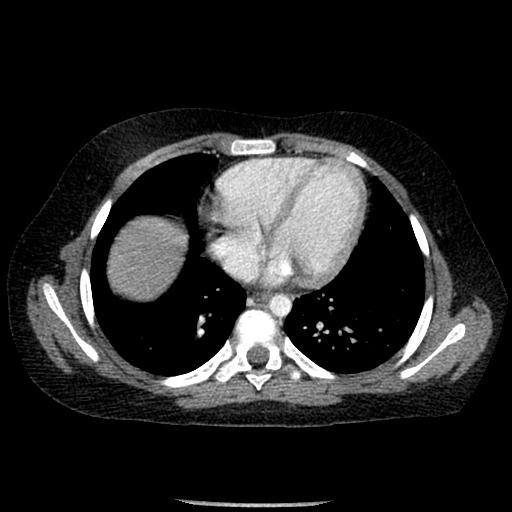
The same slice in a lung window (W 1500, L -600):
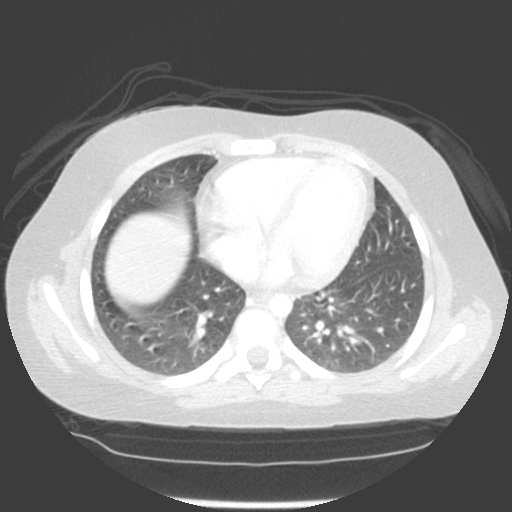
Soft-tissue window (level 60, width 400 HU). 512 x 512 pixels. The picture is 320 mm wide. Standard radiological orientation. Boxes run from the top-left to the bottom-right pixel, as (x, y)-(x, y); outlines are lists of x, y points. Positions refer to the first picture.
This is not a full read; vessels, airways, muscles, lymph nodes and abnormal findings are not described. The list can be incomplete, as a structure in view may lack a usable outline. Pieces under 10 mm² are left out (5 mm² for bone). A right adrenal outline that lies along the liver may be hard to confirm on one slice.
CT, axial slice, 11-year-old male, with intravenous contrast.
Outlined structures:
Right lung: outline (191, 154) (206, 154) (216, 160) (193, 198) (199, 236) (197, 256) (237, 284) (245, 293) (245, 299) (225, 340) (208, 359) (188, 371) (166, 375) (129, 361) (104, 332) (94, 307) (92, 256) (110, 211) (126, 191) (149, 170) with a hole (179, 201) (188, 211) (192, 232) (192, 249) (184, 271) (162, 299) (146, 306) (136, 306) (131, 312) (124, 310) (109, 293) (103, 275) (105, 254) (113, 234) (131, 215) (142, 211) (165, 211) with a hole (208, 310) (214, 314) (206, 321) (206, 333) (198, 341) (204, 350) (198, 349) (194, 356) (195, 347) (189, 342) (197, 315); about 58.7 cm² on this slice
Liver: outline (139, 215) (173, 218) (181, 222) (187, 232) (187, 250) (177, 275) (158, 297) (150, 301) (138, 301) (115, 292) (107, 278) (108, 255) (116, 234) (129, 219); about 21.7 cm² on this slice
Heart: outline (276, 156) (338, 158) (352, 164) (364, 181) (365, 211) (355, 242) (340, 270) (318, 287) (281, 289) (237, 281) (215, 260) (208, 242) (206, 209) (212, 187) (220, 174) (245, 159); about 70.8 cm² on this slice
Spinal canal: (248, 348)-(267, 363)
Esophagus: (253, 292)-(270, 304)
Left lung: outline (375, 180) (385, 187) (411, 227) (421, 254) (423, 301) (411, 332) (386, 359) (368, 369) (335, 371) (320, 365) (300, 350) (284, 324) (296, 300) (313, 293) (317, 294) (315, 298) (318, 301) (325, 298) (328, 294) (324, 289) (348, 263) (375, 209) with a hole (329, 296) (334, 299) (332, 304) (336, 308) (331, 315) (327, 311) with a hole (319, 319) (330, 333) (324, 335) (318, 344) (309, 336) with a hole (344, 324) (366, 339) (374, 351) (365, 342) (352, 346) (346, 338) (340, 338) (335, 331); about 53.0 cm² on this slice
Skeleton: outline (46, 285) (48, 285) (55, 293) (64, 315) (76, 334) (84, 342) (93, 348) (97, 355) (97, 359) (92, 359) (83, 350) (72, 334) (69, 327) (51, 308) (44, 292); (80, 271)-(93, 322); outline (106, 202) (109, 202) (110, 204) (107, 216) (98, 232) (92, 236) (91, 229) (94, 220) (98, 212); outline (249, 310) (258, 310) (270, 318) (274, 322) (275, 328) (275, 331) (267, 341) (256, 341) (247, 350) (246, 360) (250, 369) (236, 371) (225, 381) (221, 381) (216, 377) (218, 373) (216, 368) (205, 379) (195, 383) (177, 387) (166, 383) (169, 378) (186, 374) (203, 365) (227, 342) (231, 348) (231, 354) (228, 358) (221, 361) (218, 366) (229, 363) (236, 356) (236, 347) (240, 342) (237, 329) (240, 317); (232, 140)-(273, 153); (247, 374)-(269, 389); (266, 344)-(280, 369); outline (286, 338) (304, 356) (317, 366) (328, 372) (331, 375) (331, 377) (326, 378) (314, 376) (301, 368) (296, 361) (284, 351) (284, 342); (290, 370)-(299, 379); (347, 152)-(365, 165); outline (458, 324) (463, 324) (465, 328) (464, 334) (458, 340) (448, 344) (410, 376) (402, 377) (401, 374) (404, 370) (418, 365) (431, 355) (446, 338) (451, 330); outline (430, 299) (431, 315) (425, 334) (413, 352) (408, 357) (402, 360) (409, 340) (420, 318) (422, 310) (426, 302); outline (412, 216) (417, 220) (424, 233) (427, 241) (427, 253) (425, 253) (422, 250) (418, 243) (410, 219)
Outer skin contour: outline (172, 107) (206, 107) (269, 116) (300, 116) (336, 110) (364, 112) (404, 126) (437, 153) (457, 185) (507, 294) (501, 326) (489, 359) (474, 388) (457, 410) (435, 417) (321, 427) (169, 425) (86, 415) (58, 403) (38, 387) (22, 359) (8, 315) (6, 280) (14, 248) (70, 160) (87, 141) (120, 120)